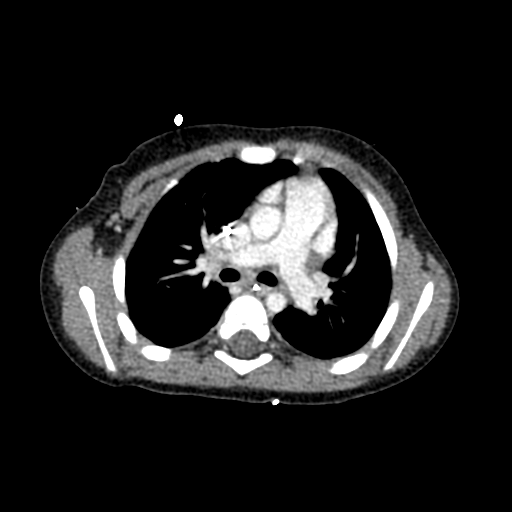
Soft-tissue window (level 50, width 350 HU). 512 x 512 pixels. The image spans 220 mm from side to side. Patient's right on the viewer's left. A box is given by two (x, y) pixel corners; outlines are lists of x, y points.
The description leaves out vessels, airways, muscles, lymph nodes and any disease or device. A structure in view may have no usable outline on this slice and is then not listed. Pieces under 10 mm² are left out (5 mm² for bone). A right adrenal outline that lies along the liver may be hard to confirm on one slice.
Axial CT, male aged 2, IV contrast given.
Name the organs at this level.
Right lung, heart, vertebral canal, esophagus and left lung.
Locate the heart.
Outline (300, 176) (315, 176) (323, 182) (335, 212) (331, 251) (318, 267) (319, 285) (315, 294) (304, 301) (294, 298) (276, 265) (222, 264) (214, 259) (209, 248) (213, 236) (235, 221) (257, 195) (284, 180).
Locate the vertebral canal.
At (229, 329)-(258, 358).
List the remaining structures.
Right lung: outline (229, 159) (250, 166) (266, 166) (279, 161) (281, 172) (255, 191) (234, 219) (215, 223) (210, 231) (206, 218) (211, 207) (206, 209) (201, 204) (195, 256) (175, 257) (171, 261) (173, 264) (188, 267) (158, 275) (154, 285) (175, 278) (199, 278) (201, 292) (216, 284) (225, 289) (227, 300) (215, 322) (203, 333) (175, 345) (161, 345) (136, 326) (130, 313) (126, 295) (128, 260) (160, 201) (199, 166) (219, 164)
Esophagus: (241, 281)-(270, 297)
Left lung: outline (325, 171) (340, 174) (367, 205) (387, 255) (389, 291) (379, 322) (358, 347) (346, 353) (319, 357) (291, 343) (274, 319) (289, 308) (317, 318) (325, 308) (331, 307) (337, 311) (341, 324) (346, 322) (340, 308) (350, 302) (336, 300) (336, 293) (347, 293) (343, 288) (337, 288) (336, 283) (346, 278) (358, 263) (360, 231) (353, 236) (353, 253) (341, 272) (335, 275) (326, 271) (324, 267) (338, 253) (340, 216) (334, 192) (324, 178)
Bone: outline (83, 286) (87, 286) (93, 292) (97, 327) (103, 344) (113, 364) (114, 368) (112, 370) (109, 369) (106, 364) (90, 317) (79, 296) (79, 290); (112, 257)-(124, 301); (117, 313)-(136, 343); (142, 345)-(169, 361); (163, 180)-(176, 191); outline (217, 351) (222, 351) (228, 356) (239, 360) (255, 360) (262, 354) (269, 354) (271, 356) (271, 359) (264, 364) (241, 374) (218, 358) (215, 355); (219, 295)-(269, 341); (242, 147)-(274, 162); (331, 353)-(366, 374); outline (368, 193) (371, 194) (377, 201) (391, 226) (395, 238) (397, 251) (396, 261) (394, 265) (392, 264) (382, 232) (370, 205) (367, 196); (372, 302)-(398, 347); outline (429, 282) (431, 282) (433, 286) (431, 301) (416, 322) (393, 364) (390, 367) (386, 368) (387, 363) (405, 336) (420, 300) (422, 292)
Body surface (skin): outline (212, 123) (332, 128) (370, 144) (393, 166) (445, 255) (458, 291) (453, 327) (438, 352) (419, 371) (389, 388) (356, 399) (331, 404) (290, 405) (174, 395) (109, 385) (85, 373) (66, 355) (48, 326) (40, 296) (41, 267) (52, 240) (90, 197) (107, 172) (117, 163) (122, 163) (136, 147) (178, 127)